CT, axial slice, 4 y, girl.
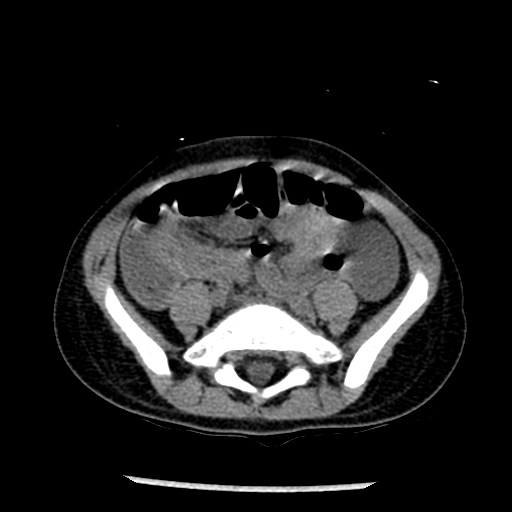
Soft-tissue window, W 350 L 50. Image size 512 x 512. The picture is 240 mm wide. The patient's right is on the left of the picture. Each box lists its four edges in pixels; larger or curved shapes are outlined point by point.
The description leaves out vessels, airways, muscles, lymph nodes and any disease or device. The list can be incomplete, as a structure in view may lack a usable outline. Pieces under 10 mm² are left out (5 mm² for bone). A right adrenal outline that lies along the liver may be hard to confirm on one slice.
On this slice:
Large intestine at outline (128, 225) (137, 229) (160, 261) (173, 270) (187, 275) (168, 305) (162, 310) (155, 311) (141, 305) (132, 297) (124, 283) (120, 269) (119, 250) (124, 229); outline (171, 234) (183, 236) (200, 245) (236, 251) (249, 263) (250, 279) (248, 283) (237, 285) (222, 277) (199, 275) (175, 267) (166, 259) (161, 248) (162, 239). The small intestine is at outline (256, 160) (330, 178) (356, 190) (388, 224) (397, 239) (399, 269) (392, 290) (378, 300) (368, 301) (342, 279) (327, 277) (305, 294) (285, 299) (273, 297) (259, 287) (250, 260) (239, 249) (202, 243) (184, 233) (171, 231) (158, 241) (162, 259) (132, 222) (130, 216) (135, 206) (158, 187) (181, 178) (241, 167). The skeleton is at outline (108, 288) (113, 291) (119, 303) (130, 318) (162, 350) (165, 355) (169, 371) (168, 374) (158, 374) (145, 363) (135, 345) (112, 317) (106, 307) (106, 294); outline (260, 304) (277, 308) (310, 333) (322, 337) (339, 351) (340, 357) (316, 362) (302, 351) (250, 348) (225, 351) (213, 366) (195, 364) (184, 357) (193, 345) (231, 315); outline (226, 364) (231, 365) (237, 376) (252, 386) (255, 389) (255, 391) (247, 391) (218, 382) (215, 378) (215, 373) (218, 370) (222, 369); outline (297, 368) (305, 370) (308, 374) (307, 379) (303, 383) (292, 385) (267, 397) (264, 397) (262, 395) (267, 388) (279, 383); outline (418, 273) (422, 274) (427, 281) (426, 299) (387, 339) (377, 353) (364, 381) (356, 387) (347, 386) (344, 382) (354, 356) (361, 346) (394, 313). The outer skin contour is at outline (238, 134) (301, 136) (346, 152) (378, 176) (445, 242) (461, 280) (465, 340) (447, 380) (414, 411) (385, 425) (365, 429) (313, 429) (265, 437) (206, 435) (143, 419) (116, 407) (91, 391) (64, 360) (54, 331) (54, 300) (66, 257) (84, 223) (131, 176) (159, 154) (186, 144).